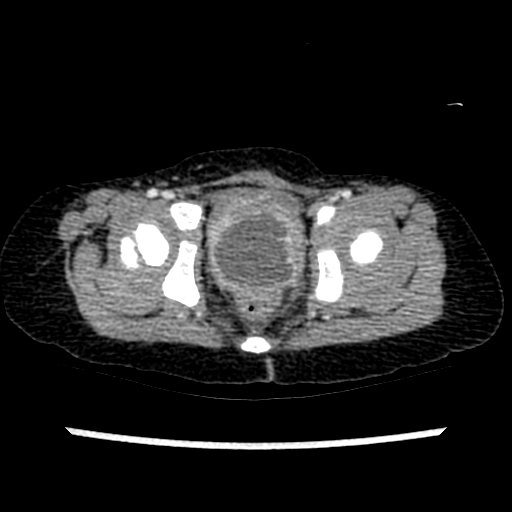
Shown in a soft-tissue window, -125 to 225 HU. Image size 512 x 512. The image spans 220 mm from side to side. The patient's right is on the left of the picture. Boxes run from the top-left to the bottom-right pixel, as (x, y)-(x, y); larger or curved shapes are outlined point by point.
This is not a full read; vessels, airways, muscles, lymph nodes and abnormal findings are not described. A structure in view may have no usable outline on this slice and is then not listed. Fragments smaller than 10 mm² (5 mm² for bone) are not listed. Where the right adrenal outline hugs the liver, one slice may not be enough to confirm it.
Transverse CT slice, boy, 2 years old, with intravenous and oral contrast.
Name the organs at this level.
Bladder, rectum, prostate gland, head of the right femur and head of the left femur.
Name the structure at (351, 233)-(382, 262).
Head of the left femur.
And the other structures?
- Bladder: outline (232, 189) (260, 189) (272, 192) (282, 192) (288, 195) (295, 202) (296, 209) (294, 211) (289, 211) (271, 202) (235, 202) (223, 205) (214, 205) (211, 202) (211, 198) (216, 192)
- Rectum: (234, 295)-(282, 335)
- Prostate gland: outline (237, 204) (276, 206) (295, 218) (302, 227) (307, 244) (306, 258) (301, 276) (292, 288) (269, 294) (238, 294) (226, 290) (214, 276) (206, 253) (208, 229) (221, 211)
- Head of the right femur: (120, 223)-(168, 267)
- Remaining bones: (162, 241)-(199, 306); (170, 203)-(201, 229); (241, 337)-(269, 352); (316, 250)-(342, 301); (317, 206)-(334, 224)
- Body surface (skin): outline (254, 146) (296, 152) (332, 172) (398, 178) (427, 188) (449, 201) (472, 228) (497, 274) (503, 310) (494, 332) (484, 342) (466, 351) (380, 377) (327, 385) (231, 386) (197, 383) (82, 361) (33, 339) (11, 319) (1, 302) (1, 238) (39, 196) (67, 184) (155, 170) (209, 150)